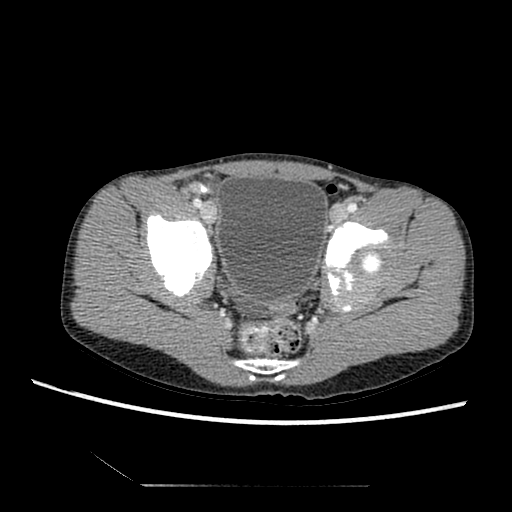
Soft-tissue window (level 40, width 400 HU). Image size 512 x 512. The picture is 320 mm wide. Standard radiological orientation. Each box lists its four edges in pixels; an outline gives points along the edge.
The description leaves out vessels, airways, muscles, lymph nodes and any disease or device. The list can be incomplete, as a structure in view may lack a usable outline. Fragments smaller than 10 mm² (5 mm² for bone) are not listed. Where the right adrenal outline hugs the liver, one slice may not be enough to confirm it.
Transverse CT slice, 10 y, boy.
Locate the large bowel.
At left=321, top=181, right=341, bottom=197.
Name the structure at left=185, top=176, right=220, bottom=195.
Small bowel.
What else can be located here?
Bladder: outline (244, 174) (305, 180) (318, 187) (325, 197) (326, 221) (319, 263) (305, 289) (290, 299) (271, 302) (248, 299) (233, 288) (224, 270) (215, 235) (219, 212) (215, 193) (225, 179)
Rectum: outline (285, 302) (298, 304) (293, 318) (302, 338) (299, 351) (278, 355) (257, 355) (241, 351) (237, 343) (236, 333) (242, 321) (257, 310)
Head of the left femur: left=362, top=251, right=382, bottom=271
Remaining bones: outline (151, 215) (159, 215) (167, 221) (195, 220) (206, 231) (211, 248) (210, 264) (200, 279) (197, 275) (195, 276) (196, 280) (189, 291) (181, 296) (165, 287) (163, 276) (157, 272) (152, 263) (147, 244) (147, 219); left=235, top=359, right=297, bottom=373; left=276, top=376, right=281, bottom=379; outline (346, 222) (356, 222) (373, 230) (381, 229) (387, 235) (387, 238) (375, 244) (369, 243) (356, 248) (350, 255) (345, 266) (340, 267) (338, 271) (335, 267) (328, 266) (326, 264) (326, 251) (328, 243) (335, 230); left=328, top=273, right=340, bottom=295; left=344, top=271, right=352, bottom=289
Body surface (skin): outline (249, 152) (292, 154) (322, 160) (369, 176) (412, 184) (447, 203) (465, 225) (473, 254) (473, 324) (465, 343) (448, 357) (395, 383) (361, 393) (312, 400) (187, 391) (132, 373) (76, 342) (62, 322) (60, 298) (68, 240) (85, 204) (107, 183) (130, 172) (171, 168)